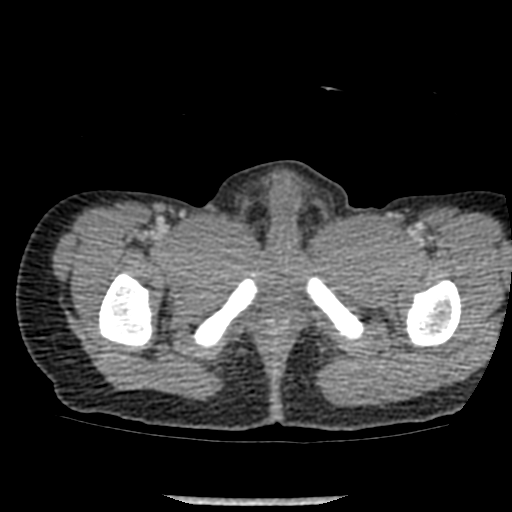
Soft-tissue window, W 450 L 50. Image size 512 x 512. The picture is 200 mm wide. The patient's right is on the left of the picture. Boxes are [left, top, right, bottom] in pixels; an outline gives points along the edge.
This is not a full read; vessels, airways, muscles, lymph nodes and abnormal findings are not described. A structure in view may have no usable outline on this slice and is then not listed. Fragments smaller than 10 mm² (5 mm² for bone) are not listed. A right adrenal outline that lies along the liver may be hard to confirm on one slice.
Transverse CT slice, 3-year-old male, IV and oral contrast given.
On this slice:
| Organ or tissue | Where |
|---|---|
| Rectum | outline 272,305 284,307 290,315 290,324 287,335 280,350 273,358 267,354 264,348 258,327 258,313 260,309 265,306; 2.0 cm² |
| Right proximal femur | outline 121,273 133,278 148,293 151,333 149,339 140,345 127,345 107,339 99,331 98,318 102,300 115,277; 4.6 cm² |
| Left proximal femur | outline 444,280 451,281 457,289 460,301 459,322 452,335 442,343 434,346 418,345 410,339 407,332 408,309 417,293; 4.3 cm² |
| Other bones | outline 245,279 252,280 257,290 251,302 230,321 221,337 215,344 204,346 197,343 194,337 196,331 208,318 223,307 238,285; outline 313,277 319,279 338,301 361,323 363,330 358,337 350,339 345,335 342,335 340,331 335,327 334,323 328,315 314,302 307,291 308,282 |
| Skin surface | outline 274,161 293,161 309,166 336,183 355,201 366,205 415,195 482,191 497,196 510,207 507,212 511,239 511,277 507,299 510,308 489,359 465,401 451,413 430,421 354,432 292,428 237,433 184,430 83,413 66,405 30,356 16,312 20,262 28,239 44,214 65,198 93,190 139,191 199,201 234,174 |